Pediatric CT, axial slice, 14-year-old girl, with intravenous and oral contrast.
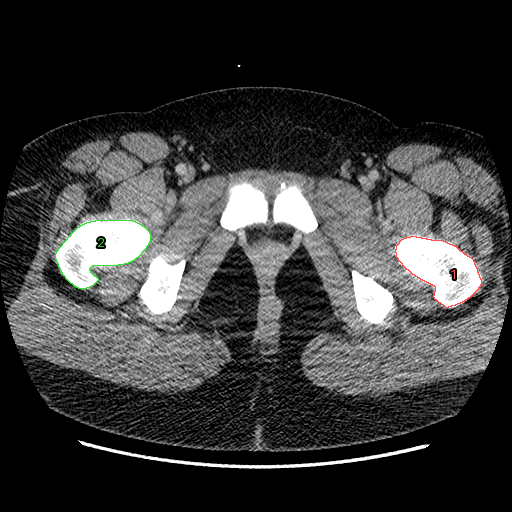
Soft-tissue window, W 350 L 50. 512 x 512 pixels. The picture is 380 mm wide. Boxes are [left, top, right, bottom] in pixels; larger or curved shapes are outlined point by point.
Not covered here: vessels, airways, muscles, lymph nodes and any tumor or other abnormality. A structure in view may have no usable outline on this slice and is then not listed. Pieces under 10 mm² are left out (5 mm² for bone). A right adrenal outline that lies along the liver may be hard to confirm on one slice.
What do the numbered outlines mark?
1: upper left femur
2: upper right femur
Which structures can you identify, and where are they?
Upper right femur: outline 95,220 135,221 149,231 150,241 141,254 128,263 93,265 89,269 98,280 93,285 81,289 70,283 62,274 55,253 77,227. Upper left femur: outline 410,236 443,240 471,257 481,279 478,289 464,301 448,307 434,299 435,287 412,274 396,257 396,245 401,239. The remaining bones are at [140, 256, 185, 313]; [220, 183, 267, 229]; [273, 183, 317, 232]; [352, 270, 393, 323]. The body surface (skin) is at outline 244,86 274,86 328,94 365,106 402,126 436,122 464,128 478,135 485,144 510,217 510,294 485,368 464,403 450,417 406,435 343,449 314,453 210,452 144,443 88,427 55,411 39,391 14,339 1,293 1,218 24,149 40,135 76,120 116,112 143,112 196,94.